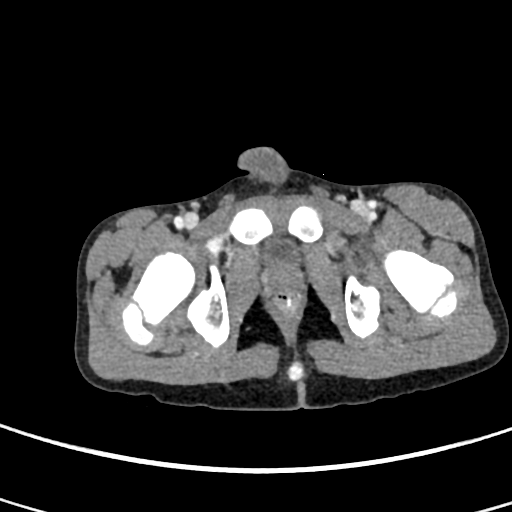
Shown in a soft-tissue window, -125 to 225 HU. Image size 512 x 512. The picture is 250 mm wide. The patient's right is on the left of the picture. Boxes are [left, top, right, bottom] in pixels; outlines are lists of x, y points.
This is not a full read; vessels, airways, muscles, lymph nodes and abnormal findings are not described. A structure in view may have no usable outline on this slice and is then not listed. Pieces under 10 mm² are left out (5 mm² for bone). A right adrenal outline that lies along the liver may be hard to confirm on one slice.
Axial CT, 5 y, boy, with contrast.
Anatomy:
Urinary bladder: [263, 237, 300, 265]
Rectum: [272, 289, 301, 315]
Prostate: [266, 264, 304, 293]
Right proximal femur: outline 164,252 173,252 184,258 193,267 195,281 187,295 157,324 151,325 146,322 143,324 153,337 146,345 141,345 133,341 126,333 122,322 122,312 132,300 132,295 150,261
Left proximal femur: outline 393,250 414,252 434,264 445,267 453,275 456,304 449,314 439,317 428,312 419,313 415,310 385,271 383,257 387,252
Other bones: outline 211,266 216,268 224,289 229,323 229,331 226,339 216,347 195,329 187,316 188,308 194,299 203,290 208,290 210,288 212,281; [208, 240, 219, 252]; [230, 208, 272, 244]; [288, 206, 322, 242]; [291, 366, 300, 378]; [345, 276, 379, 337]
Skin surface: outline 257,147 274,150 300,170 335,182 349,185 426,182 455,193 469,207 483,235 495,286 510,314 510,350 488,369 448,385 327,409 224,411 200,406 182,407 106,391 92,384 79,369 74,353 76,272 80,252 89,234 103,220 123,210 186,200 217,188 231,178 243,154